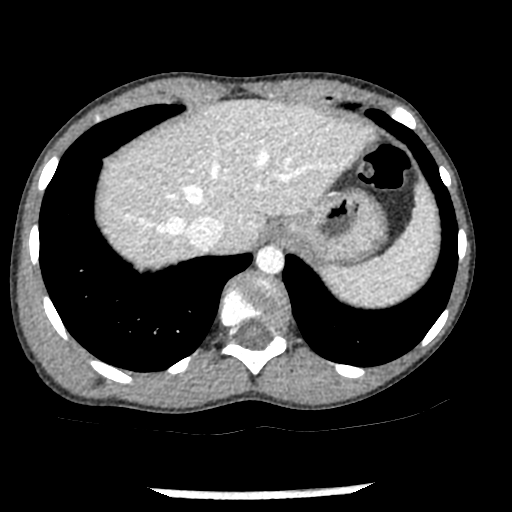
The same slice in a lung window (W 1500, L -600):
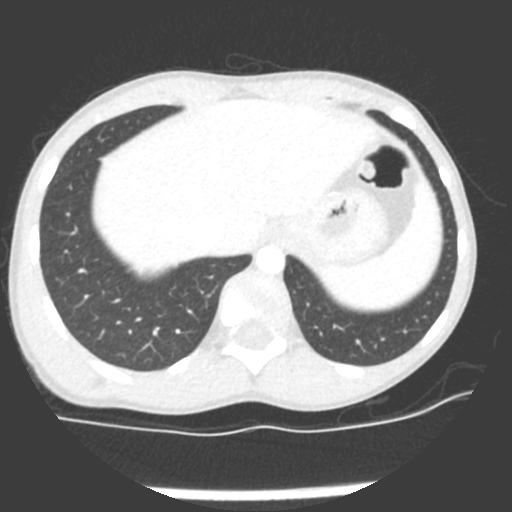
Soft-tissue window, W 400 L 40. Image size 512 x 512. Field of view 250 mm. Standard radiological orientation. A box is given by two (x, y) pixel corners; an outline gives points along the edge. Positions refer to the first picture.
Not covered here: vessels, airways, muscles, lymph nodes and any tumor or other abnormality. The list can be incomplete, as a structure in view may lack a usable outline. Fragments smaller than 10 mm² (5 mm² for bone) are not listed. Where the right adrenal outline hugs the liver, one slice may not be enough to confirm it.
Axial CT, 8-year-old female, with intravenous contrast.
On this slice:
- Right lung: outline (159, 104) (182, 109) (99, 158) (101, 164) (91, 199) (91, 216) (98, 234) (138, 276) (157, 276) (183, 262) (207, 256) (249, 254) (251, 261) (223, 284) (213, 320) (205, 336) (188, 355) (163, 369) (136, 371) (97, 357) (64, 324) (48, 292) (40, 266) (40, 211) (46, 189) (62, 157) (85, 132) (121, 114)
- Liver: outline (240, 100) (267, 100) (320, 110) (370, 128) (376, 137) (359, 152) (351, 166) (335, 178) (315, 205) (303, 211) (267, 216) (262, 224) (260, 241) (250, 249) (217, 253) (215, 247) (226, 225) (218, 217) (204, 215) (194, 218) (185, 231) (196, 251) (194, 255) (153, 270) (136, 266) (116, 248) (98, 222) (96, 199) (104, 162) (123, 147) (164, 126) (214, 104)
- Spinal canal: (240, 320)-(270, 350)
- Esophagus: (264, 219)-(285, 239)
- Left lung: outline (370, 110) (381, 111) (408, 128) (433, 159) (453, 207) (457, 225) (457, 265) (443, 310) (410, 349) (384, 363) (353, 365) (323, 357) (304, 338) (284, 282) (286, 257) (290, 254) (298, 258) (337, 303) (353, 310) (373, 312) (389, 310) (415, 296) (432, 277) (442, 250) (442, 218) (430, 182) (408, 145) (367, 115)
- Stomach: outline (350, 187) (369, 194) (385, 217) (386, 236) (374, 254) (352, 264) (327, 264) (317, 261) (286, 241) (285, 216) (311, 210)
- Spleen: outline (418, 183) (429, 189) (438, 222) (438, 250) (428, 275) (413, 292) (390, 305) (363, 307) (347, 302) (330, 288) (321, 271) (331, 266) (360, 264) (389, 249) (410, 222)
- Large intestine: (355, 141)-(414, 191)
- Bones: (29, 226)-(39, 263); (38, 157)-(57, 189); (43, 297)-(67, 339); outline (92, 361) (98, 361) (115, 368) (129, 376) (131, 380) (127, 383) (123, 383) (110, 379) (94, 369) (91, 364); (168, 357)-(190, 374); outline (232, 291) (238, 293) (241, 296) (241, 299) (246, 304) (249, 304) (255, 311) (259, 313) (245, 317) (233, 325) (224, 324) (222, 321) (222, 310) (225, 303) (224, 299); outline (276, 336) (279, 336) (284, 339) (285, 349) (281, 353) (270, 358) (256, 373) (253, 373) (241, 360) (222, 351) (227, 345) (231, 343) (250, 350) (264, 350); (336, 364)-(363, 378); (392, 107)-(415, 128); outline (446, 310) (447, 318) (445, 323) (437, 334) (429, 342) (423, 345) (422, 342) (425, 336) (442, 313); (440, 166)-(450, 185); (458, 230)-(466, 258)
- Skin surface: outline (168, 72) (223, 76) (336, 73) (384, 88) (416, 111) (457, 177) (471, 229) (473, 264) (467, 295) (453, 325) (436, 348) (411, 371) (377, 393) (338, 407) (294, 409) (258, 401) (241, 401) (187, 413) (84, 405) (62, 397) (42, 381) (20, 345) (9, 290) (14, 230) (28, 178) (54, 136) (88, 104) (124, 84)